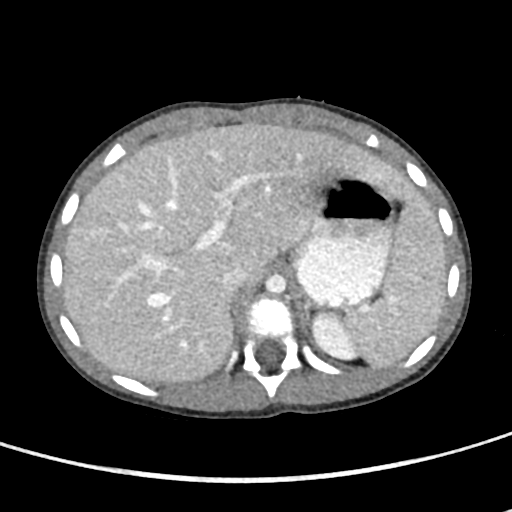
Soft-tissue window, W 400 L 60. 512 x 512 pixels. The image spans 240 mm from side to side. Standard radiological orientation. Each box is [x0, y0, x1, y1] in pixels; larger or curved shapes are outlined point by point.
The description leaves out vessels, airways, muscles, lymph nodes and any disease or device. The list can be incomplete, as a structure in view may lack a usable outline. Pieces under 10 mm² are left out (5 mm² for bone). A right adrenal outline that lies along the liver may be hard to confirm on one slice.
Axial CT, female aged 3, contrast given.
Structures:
Liver at outline 234,126 297,129 352,142 399,173 430,206 424,201 398,197 363,175 342,170 320,173 308,184 314,210 310,226 265,270 258,284 253,288 246,287 251,273 245,265 229,267 219,274 233,330 231,352 219,368 192,381 157,383 107,367 87,345 64,299 64,255 82,201 106,175 153,144 192,132. The stomach is at outline 329,172 349,173 373,181 389,193 393,203 394,225 383,283 373,298 352,307 318,307 296,280 289,262 291,249 316,219 309,186 318,176. Left adrenal: outline 296,288 301,288 305,291 314,304 308,308 308,319 306,319 305,317 304,310 306,298 299,290 295,289. Left kidney at [313, 313, 358, 359]. Spleen at outline 407,200 426,204 440,227 446,259 445,300 435,328 408,355 396,363 374,369 360,356 343,318 351,313 369,312 382,292 394,231. The bone is at [50, 256, 61, 284]; [60, 317, 79, 344]; [62, 195, 77, 222]; [105, 145, 123, 164]; [115, 376, 153, 395]; outline 262,299 276,300 287,309 291,322 290,335 297,346 296,356 298,365 285,374 272,395 268,393 258,378 244,367 244,351 250,342 252,344 253,357 259,367 258,372 260,375 277,376 283,370 282,363 286,355 286,346 283,337 280,335 257,333 251,327 250,313 252,306; [305, 348, 336, 373]; [407, 337, 434, 365]; [408, 164, 425, 185]; [439, 210, 451, 233]; [448, 267, 459, 294]. The body surface (skin) is at outline 292,97 333,104 388,128 418,153 449,192 462,220 471,258 469,304 461,329 449,350 424,377 361,409 324,416 290,414 254,422 189,420 124,401 86,380 67,362 50,337 40,312 36,284 44,230 70,176 107,137 159,108 181,102 249,102.